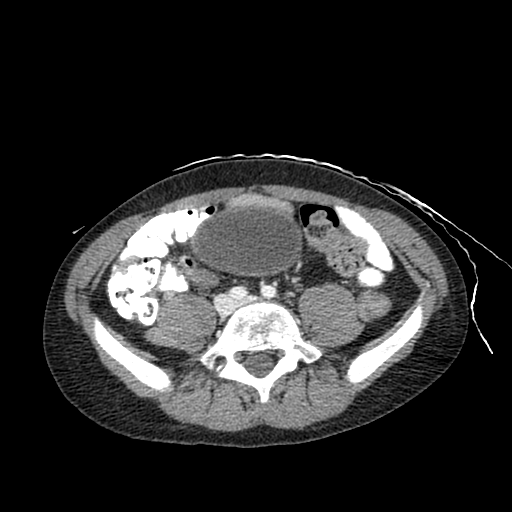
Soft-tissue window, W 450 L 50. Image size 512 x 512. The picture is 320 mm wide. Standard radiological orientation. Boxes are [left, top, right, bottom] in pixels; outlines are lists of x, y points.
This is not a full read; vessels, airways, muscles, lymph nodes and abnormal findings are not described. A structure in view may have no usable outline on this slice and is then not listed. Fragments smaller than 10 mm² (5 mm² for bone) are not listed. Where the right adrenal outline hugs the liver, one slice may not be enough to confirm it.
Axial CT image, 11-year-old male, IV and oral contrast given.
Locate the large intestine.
Outline 125,246 138,257 163,259 159,280 147,292 150,299 157,301 157,318 152,326 140,325 117,316 108,301 108,272 113,260; outline 180,255 189,255 194,258 202,268 210,271 216,276 218,285 214,288 208,289 201,289 193,286 179,268 177,258; outline 307,201 331,206 350,232 367,241 365,265 356,275 342,276 331,268 322,252 316,251 308,244 298,213 300,205; [357, 291, 391, 322].
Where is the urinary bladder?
Outline 248,207 277,210 293,221 299,232 300,248 290,264 269,273 243,274 214,267 198,256 193,238 202,222 225,211.
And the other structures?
- Small intestine: outline 210,204 216,204 218,206 217,211 203,218 186,240 169,245 167,253 163,257 138,255 127,243 129,238 139,228 157,215 177,210 205,207; outline 166,260 171,260 174,263 189,288 183,292 166,290 159,295 153,297 150,294 150,292 158,286 162,277; outline 243,193 260,193 285,200 293,206 294,214 291,215 281,209 265,205 245,205 226,210 223,208 224,203 229,198; outline 336,205 347,206 351,208 364,217 373,226 391,252 393,257 392,271 383,269 368,261 368,239 365,236 355,233 347,226 336,209; [358, 267, 385, 287]
- Bones: outline 96,319 125,348 160,369 168,377 169,384 167,387 160,390 143,383 103,349 98,343 94,333; outline 251,304 281,306 294,320 302,340 321,353 309,362 299,358 294,369 283,373 273,382 264,402 260,400 260,394 253,386 220,376 227,363 224,355 212,353 207,357 207,363 201,360 218,341 236,313 with a hole 272,346 283,349 285,355 263,378 249,374 233,358 238,350 259,350; outline 418,306 420,306 421,309 421,322 417,331 369,375 357,382 350,381 348,377 348,370 352,362 364,352 378,346 397,331
- Skin surface: outline 246,154 282,154 331,164 379,184 423,211 455,256 470,297 469,328 458,354 437,379 396,409 359,427 304,443 262,447 184,445 133,439 100,426 66,398 46,361 42,339 44,314 58,269 87,230 149,185 204,162